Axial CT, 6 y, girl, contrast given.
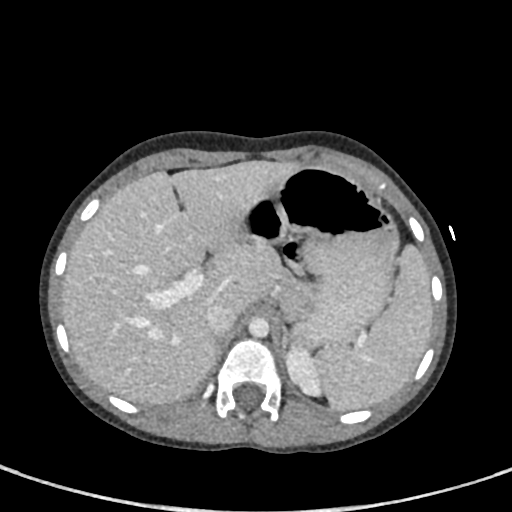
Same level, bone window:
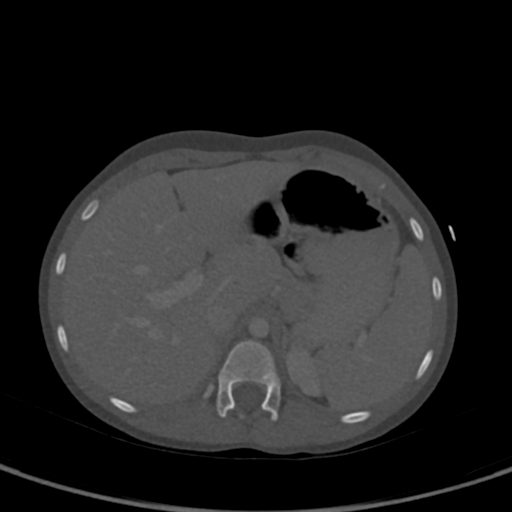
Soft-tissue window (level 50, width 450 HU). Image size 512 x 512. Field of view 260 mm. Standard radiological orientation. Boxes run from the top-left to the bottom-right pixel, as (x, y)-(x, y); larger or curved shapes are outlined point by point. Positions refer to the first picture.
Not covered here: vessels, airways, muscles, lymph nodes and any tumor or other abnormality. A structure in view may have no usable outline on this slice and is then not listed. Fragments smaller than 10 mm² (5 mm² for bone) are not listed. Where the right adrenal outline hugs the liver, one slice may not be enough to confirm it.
On this slice:
The liver is at outline (245, 161) (300, 162) (302, 166) (286, 176) (272, 196) (256, 200) (242, 221) (248, 234) (268, 242) (279, 254) (281, 269) (277, 283) (242, 315) (220, 303) (207, 308) (205, 316) (219, 341) (221, 353) (208, 380) (191, 399) (145, 406) (93, 383) (72, 358) (62, 313) (66, 266) (82, 231) (110, 194) (148, 174) (163, 171) (172, 177) (177, 172) (218, 168). The spinal canal is at (233, 383)-(264, 409). Stomach at outline (311, 166) (341, 172) (363, 186) (392, 218) (399, 237) (393, 282) (383, 310) (351, 343) (327, 344) (312, 351) (289, 336) (294, 324) (310, 311) (319, 286) (316, 276) (302, 259) (307, 235) (289, 232) (278, 239) (263, 239) (249, 233) (244, 225) (249, 210) (256, 202) (273, 198) (287, 177). Pancreas at (278, 267)-(316, 321). Small intestine: (281, 239)-(307, 276). The left kidney is at (285, 343)-(322, 396). Spleen: outline (408, 244) (422, 256) (431, 289) (432, 325) (423, 356) (407, 383) (391, 396) (365, 407) (334, 410) (328, 403) (314, 356) (327, 347) (343, 346) (357, 350) (365, 343) (374, 322) (395, 295) (400, 256). Bones: (55, 252)-(66, 274); (57, 325)-(68, 351); (81, 200)-(98, 220); (109, 396)-(136, 412); outline (240, 342) (259, 343) (268, 350) (272, 357) (280, 385) (279, 401) (276, 407) (277, 418) (275, 420) (271, 419) (269, 411) (261, 407) (266, 396) (266, 386) (252, 380) (236, 382) (232, 386) (231, 392) (235, 403) (234, 407) (229, 409) (224, 417) (218, 413) (218, 375) (229, 353); (340, 411)-(370, 423); (409, 218)-(423, 240); (415, 350)-(433, 379); (431, 276)-(442, 300). The skin surface is at outline (182, 131) (243, 136) (302, 131) (340, 134) (375, 152) (423, 203) (441, 231) (451, 261) (456, 321) (451, 351) (441, 376) (426, 399) (407, 418) (363, 443) (326, 453) (272, 453) (244, 448) (201, 451) (167, 447) (134, 437) (99, 418) (71, 392) (49, 353) (40, 316) (40, 274) (48, 243) (71, 202) (114, 159) (140, 142).